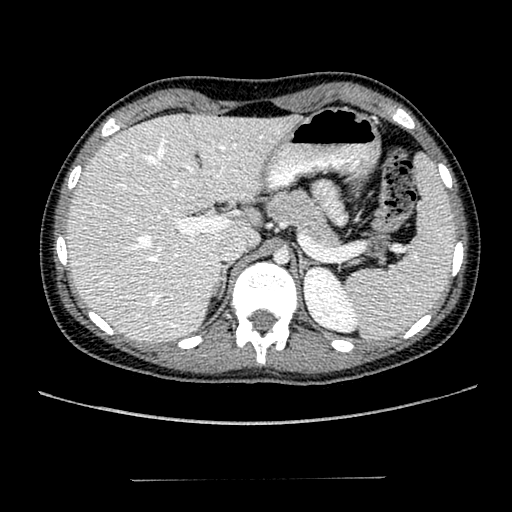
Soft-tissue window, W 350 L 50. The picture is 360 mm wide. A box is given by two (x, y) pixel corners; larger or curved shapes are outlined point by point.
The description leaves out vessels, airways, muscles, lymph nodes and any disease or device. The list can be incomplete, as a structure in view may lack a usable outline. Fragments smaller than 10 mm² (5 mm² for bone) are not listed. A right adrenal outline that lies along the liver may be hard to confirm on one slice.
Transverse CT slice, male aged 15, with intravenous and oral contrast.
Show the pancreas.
Outline (293, 190) (301, 190) (312, 198) (330, 228) (341, 241) (339, 245) (324, 245) (304, 229) (287, 221) (271, 218) (266, 209) (268, 199) (274, 194); 10.7 cm².
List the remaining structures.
- Spinal canal: (250, 309)-(276, 330)
- Liver: outline (172, 114) (248, 118) (299, 114) (300, 117) (273, 145) (261, 167) (258, 188) (251, 203) (252, 225) (259, 235) (258, 244) (236, 258) (218, 276) (201, 323) (195, 330) (170, 341) (146, 342) (127, 337) (111, 327) (82, 298) (70, 270) (67, 228) (72, 200) (95, 152) (126, 128); 174.6 cm²
- Spleen: outline (418, 152) (435, 164) (449, 195) (454, 232) (451, 270) (428, 313) (398, 335) (379, 340) (367, 339) (359, 332) (356, 308) (344, 285) (353, 272) (384, 269) (407, 253) (417, 233) (418, 205) (422, 198) (414, 167); 46.6 cm²
- Stomach: outline (334, 106) (359, 111) (377, 127) (380, 154) (367, 180) (353, 188) (338, 173) (318, 170) (299, 175) (293, 184) (279, 191) (261, 191) (262, 174) (274, 148) (307, 116); 34.0 cm²
- Small intestine: outline (319, 178) (326, 178) (331, 180) (337, 186) (341, 200) (347, 213) (347, 221) (343, 226) (336, 225) (315, 199) (310, 189) (310, 185) (313, 181); 5.4 cm²
- Large intestine: outline (398, 145) (405, 148) (411, 157) (417, 201) (411, 213) (391, 236) (387, 251) (380, 259) (373, 257) (367, 250) (367, 246) (372, 233) (371, 223) (374, 212) (379, 203) (384, 157) (390, 148); 16.3 cm²
- Right adrenal gland: outline (225, 270) (227, 271) (224, 292) (221, 298) (219, 298) (219, 289) (213, 299) (212, 295) (217, 281); 1.2 cm²
- Left adrenal gland: outline (298, 248) (307, 259) (318, 263) (318, 265) (308, 266) (304, 270) (301, 278) (299, 275) (299, 254) (297, 249); 1.2 cm²
- Left kidney: (304, 267)-(356, 332); 12.0 cm²
- Bones: (56, 237)-(67, 264); (68, 166)-(80, 188); outline (90, 312) (93, 312) (107, 324) (112, 329) (113, 332) (109, 334) (98, 326) (90, 318); (102, 118)-(119, 136); (179, 336)-(201, 348); outline (258, 263) (273, 264) (283, 269) (293, 280) (296, 293) (296, 305) (287, 325) (289, 333) (284, 346) (280, 350) (276, 349) (276, 341) (268, 345) (263, 363) (257, 361) (256, 350) (250, 341) (242, 346) (238, 345) (236, 330) (239, 321) (233, 304) (236, 280) (248, 268) with a hole (259, 307) (270, 309) (281, 317) (265, 335) (253, 331) (251, 322) (245, 317); (332, 339)-(352, 352); outline (398, 109) (404, 111) (411, 118) (414, 124) (413, 127) (406, 127) (394, 120) (393, 116); outline (425, 315) (428, 315) (430, 317) (429, 321) (419, 331) (406, 338) (404, 337) (406, 332) (419, 319); (438, 164)-(452, 187); (452, 243)-(463, 275)
- Skin surface: outline (310, 72) (351, 72) (389, 86) (428, 120) (461, 167) (477, 213) (480, 251) (471, 302) (452, 335) (433, 351) (396, 369) (332, 385) (172, 381) (115, 367) (75, 347) (58, 327) (46, 300) (40, 271) (40, 229) (54, 180) (85, 130) (115, 101) (163, 78) (277, 78)